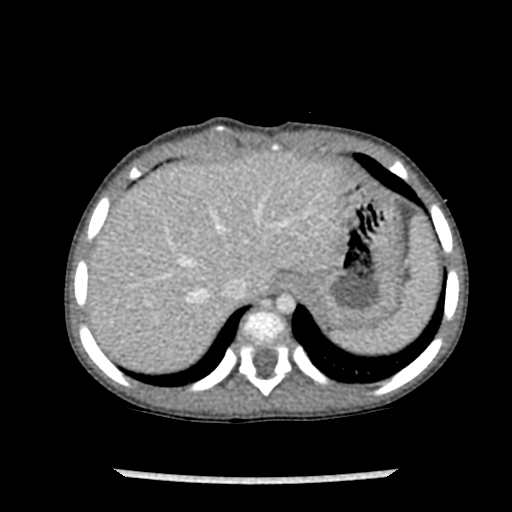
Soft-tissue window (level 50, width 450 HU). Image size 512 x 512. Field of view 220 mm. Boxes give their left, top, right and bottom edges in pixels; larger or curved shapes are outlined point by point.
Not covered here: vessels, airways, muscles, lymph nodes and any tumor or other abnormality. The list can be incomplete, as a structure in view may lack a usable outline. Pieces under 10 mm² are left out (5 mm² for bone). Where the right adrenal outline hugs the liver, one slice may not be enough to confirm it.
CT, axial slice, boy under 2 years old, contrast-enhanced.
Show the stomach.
Outline (353, 177) (379, 187) (390, 196) (397, 209) (403, 246) (396, 271) (398, 304) (390, 316) (379, 322) (330, 328) (316, 315) (304, 295) (304, 288) (330, 269) (336, 204) (340, 192); area 18.7 cm².
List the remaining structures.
Vertebral canal: left=254, top=348, right=278, bottom=376
Right lung: outline (237, 312) (240, 314) (233, 337) (218, 363) (209, 372) (196, 378) (188, 379) (180, 384) (161, 384) (153, 381) (154, 378) (178, 374) (189, 370) (196, 365) (209, 351) (228, 320); area 2.5 cm²
Left lung: outline (299, 306) (307, 311) (320, 334) (331, 345) (354, 361) (355, 365) (348, 377) (335, 377) (320, 368) (315, 364) (304, 346) (296, 338) (292, 322) (294, 313); outline (358, 155) (363, 155) (371, 158) (390, 173) (399, 178) (410, 188) (415, 198) (411, 199) (380, 181) (358, 160); outline (438, 310) (440, 313) (439, 322) (431, 339) (424, 348) (410, 361) (392, 371) (387, 372) (383, 372) (379, 369) (374, 370) (369, 367) (367, 364) (368, 362) (379, 358) (395, 356) (415, 342) (424, 332); area 7.0 cm²
Esophagus: left=280, top=272, right=303, bottom=287
Liver: outline (267, 152) (306, 156) (339, 168) (348, 176) (347, 183) (335, 196) (327, 269) (320, 274) (279, 269) (264, 296) (234, 308) (203, 353) (183, 368) (147, 372) (116, 362) (97, 343) (87, 314) (89, 256) (112, 207) (138, 183) (170, 164) (185, 162) (223, 166); area 70.7 cm²
Spleen: outline (416, 212) (423, 214) (429, 223) (440, 259) (437, 297) (428, 318) (409, 342) (390, 351) (359, 352) (342, 346) (330, 337) (331, 331) (371, 330) (402, 309) (405, 285) (411, 276) (408, 270) (410, 218); area 9.5 cm²
Large bowel: outline (397, 199) (415, 208) (415, 211) (409, 216) (408, 221) (406, 256) (404, 256) (405, 242) (403, 225) (395, 201)
Bone: left=74, top=261, right=87, bottom=305; outline (83, 326) (88, 329) (101, 352) (120, 372) (122, 377) (127, 382) (127, 385) (124, 385) (111, 378) (90, 357) (83, 346) (80, 337) (80, 330); left=88, top=198, right=108, bottom=238; left=131, top=169, right=139, bottom=177; outline (229, 349) (235, 356) (235, 362) (228, 373) (218, 382) (206, 389) (192, 389) (192, 387) (197, 382) (208, 376) (220, 364) (226, 355) (226, 352); outline (281, 346) (287, 349) (287, 360) (290, 365) (290, 369) (265, 395) (245, 374) (239, 370) (242, 361) (240, 352) (243, 347) (251, 347) (251, 362) (255, 368) (255, 377) (261, 380) (268, 380) (276, 375) (275, 367) (278, 362) (279, 356) (277, 348); left=245, top=312, right=282, bottom=340; left=272, top=144, right=278, bottom=150; left=294, top=347, right=325, bottom=383; outline (436, 339) (439, 339) (441, 341) (439, 349) (431, 361) (417, 375) (394, 389) (380, 394) (376, 393) (376, 391) (383, 387) (399, 372) (413, 362); left=390, top=161, right=407, bottom=178; outline (434, 205) (439, 209) (443, 215) (451, 234) (452, 246) (451, 250) (448, 252) (444, 249) (442, 245) (432, 219) (431, 208); left=445, top=271, right=458, bottom=318
Body surface (skin): outline (213, 118) (259, 125) (317, 123) (368, 134) (405, 155) (441, 196) (456, 224) (465, 253) (467, 303) (461, 331) (451, 352) (420, 385) (385, 407) (346, 417) (307, 421) (199, 422) (144, 411) (109, 391) (82, 365) (66, 328) (64, 284) (70, 246) (86, 206) (108, 173) (132, 150) (175, 128)